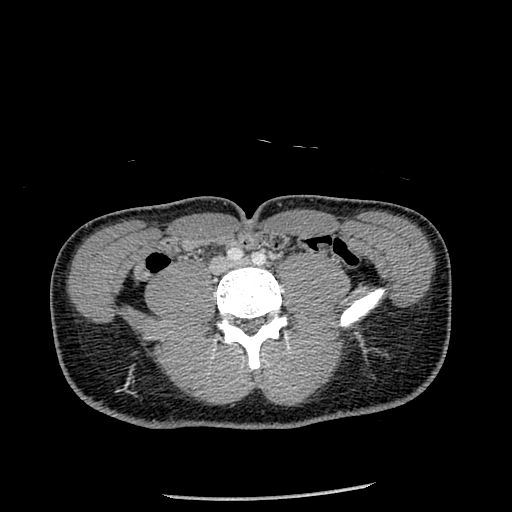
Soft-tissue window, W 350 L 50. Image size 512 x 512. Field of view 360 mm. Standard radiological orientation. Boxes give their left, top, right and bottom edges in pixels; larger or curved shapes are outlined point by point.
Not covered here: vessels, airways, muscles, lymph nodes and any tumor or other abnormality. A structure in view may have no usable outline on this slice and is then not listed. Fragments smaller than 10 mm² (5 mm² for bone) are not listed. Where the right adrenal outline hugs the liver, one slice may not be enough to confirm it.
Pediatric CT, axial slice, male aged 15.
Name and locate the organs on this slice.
- Small bowel: outline (165, 238) (232, 238) (236, 242) (233, 245) (206, 245) (178, 252) (174, 255) (171, 263) (154, 277) (145, 280) (136, 279) (133, 275) (133, 269) (136, 262) (152, 247)
- Large bowel: left=238, top=230, right=290, bottom=250; outline (317, 233) (331, 233) (342, 238) (359, 256) (361, 260) (359, 265) (357, 267) (350, 267) (330, 253) (320, 254) (308, 251) (299, 244) (299, 240) (302, 238)
- Bone: outline (240, 268) (259, 268) (272, 275) (281, 290) (281, 302) (274, 310) (256, 317) (238, 317) (220, 310) (215, 294) (218, 285) (226, 274); outline (277, 318) (285, 319) (285, 323) (279, 328) (276, 337) (266, 338) (260, 344) (259, 366) (256, 368) (252, 368) (249, 366) (247, 351) (239, 342) (235, 341) (228, 343) (224, 340) (225, 333) (221, 327) (224, 322) (238, 328) (248, 336) (253, 336) (262, 327); outline (376, 290) (381, 291) (381, 295) (377, 301) (357, 319) (344, 325) (342, 323) (343, 313) (354, 302)
- Body surface (skin): outline (292, 194) (398, 204) (425, 217) (440, 234) (451, 268) (451, 328) (443, 363) (422, 392) (383, 411) (286, 429) (142, 427) (94, 409) (74, 392) (62, 372) (54, 345) (50, 281) (60, 249) (78, 228) (111, 212) (185, 198) (215, 196) (251, 212) (268, 200)